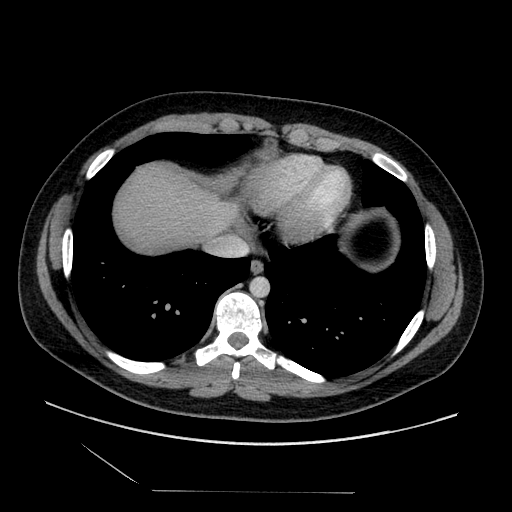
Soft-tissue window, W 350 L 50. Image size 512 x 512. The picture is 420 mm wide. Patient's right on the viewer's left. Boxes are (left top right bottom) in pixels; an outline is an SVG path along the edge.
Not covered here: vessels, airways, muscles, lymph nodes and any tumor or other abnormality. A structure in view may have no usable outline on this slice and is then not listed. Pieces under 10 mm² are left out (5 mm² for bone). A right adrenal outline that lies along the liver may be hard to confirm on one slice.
Axial CT image, 15 y, male, with intravenous and oral contrast.
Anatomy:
Right lung: outline M165 132L239 134L246 136L250 145L242 153L216 164L174 155L156 157L135 165L111 199L109 219L117 241L132 254L146 258L186 250L217 258H246L249 271L244 279L217 296L209 324L195 343L171 357L143 361L127 357L107 345L80 311L72 284L74 222L88 183L117 154L149 136Z with a hole M167 301L172 307L166 312L163 305Z; 135.9 cm²
Liver: outline M145 163L164 165L223 201L237 204V215L222 232L200 243L155 251L134 247L116 227L114 201L127 178Z; 51.6 cm²
Spinal canal: (227 332 248 348)
Heart: outline M295 152L316 154L327 165L343 166L353 181V198L348 211L333 229L311 241L289 246L281 243L264 221L244 207L240 196L244 180L251 171Z; 51.8 cm²
Esophagus: (250 260 263 274); 1.1 cm²
Left lung: outline M366 160L401 181L415 201L423 225L425 280L417 310L386 353L358 371L346 375H325L301 365L276 344L266 319V303L272 286L264 266L272 260L271 253L279 248L293 250L333 236L335 251L357 270L379 276L392 267L402 249V225L385 204L363 203L362 165Z with a hole M299 317H305L308 320L303 324L298 319Z; 123.2 cm²
Bones: (62 229 72 274); outline M111 149L113 150L112 155L93 175L89 177L87 175L88 170L94 160L103 152Z; outline M109 354H115L122 358L135 362L160 363L163 365V367L157 371L150 373H135L117 364L109 356Z; outline M237 292L248 296L258 309L261 326L257 333V339L265 348L275 354L272 368L267 367L251 354L221 353L203 365L197 363L196 352L212 344L220 334L216 313L217 305L223 297Z with a hole M234 331H242L249 338V342L239 350H235L227 342V337Z; (232 362 239 378); outline M280 357L287 361L294 362L307 370L318 374L323 380L320 382H312L286 369L278 362V359Z; outline M376 154L386 156L396 163L404 172L406 176L405 179L399 178L393 173L380 166L374 160V156Z; outline M419 312H422L423 314L417 329L407 343L396 351L400 338L404 331L412 319Z; (425 226 435 266)
Skin surface: outline M196 90L293 98L349 108L390 124L422 148L444 174L465 208L477 237L483 264V295L475 326L461 354L446 371L388 403L348 417L294 425L241 423L169 415L129 403L84 379L34 340L20 309L18 260L26 220L41 187L62 159L110 116L153 96Z